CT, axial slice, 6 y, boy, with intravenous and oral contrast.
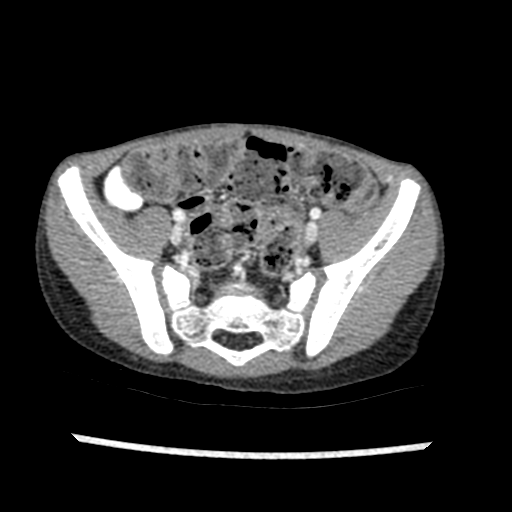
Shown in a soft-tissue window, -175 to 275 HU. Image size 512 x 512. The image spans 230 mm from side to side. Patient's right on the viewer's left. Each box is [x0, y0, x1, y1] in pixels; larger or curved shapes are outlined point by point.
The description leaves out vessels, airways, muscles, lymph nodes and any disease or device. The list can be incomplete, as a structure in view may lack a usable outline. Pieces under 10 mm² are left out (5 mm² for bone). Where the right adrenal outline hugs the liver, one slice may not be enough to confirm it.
Structures:
- Small bowel: outline 224,136 237,136 241,140 222,187 230,197 252,203 263,216 263,227 255,245 239,252 229,264 215,270 203,270 195,265 184,246 187,218 182,210 175,205 148,199 130,182 121,161 132,149 151,142
- Large bowel: outline 117,164 120,165 123,171 126,183 133,190 141,194 144,198 142,205 136,210 122,211 117,209 112,206 104,196 103,184 106,174 113,166; outline 247,135 309,149 330,148 347,153 367,167 378,186 374,202 359,211 306,203 297,256 291,266 276,277 259,270 258,253 265,228 262,209 249,199 230,194 225,188
- Bone: outline 72,166 78,168 91,209 112,241 124,253 153,263 151,274 163,315 164,329 172,345 169,353 158,353 146,343 125,284 117,278 111,262 72,217 58,185 58,178; outline 166,268 187,280 188,298 197,307 206,306 213,299 249,297 275,310 284,308 290,300 290,286 308,274 312,281 300,312 304,328 299,339 288,350 265,349 238,364 203,344 188,345 172,327 170,298 164,285 with a hole 216,327 236,332 256,329 267,342 245,352 227,350 211,340 211,331; outline 407,178 420,188 405,229 365,275 359,284 361,289 353,293 327,344 316,354 308,355 306,344 311,315 320,290 328,279 324,268 349,258 369,241 388,215 398,195 400,182
- Body surface (skin): outline 220,122 288,127 324,134 407,164 427,181 441,215 444,269 429,326 414,353 401,366 380,377 316,393 280,395 231,391 126,369 84,348 57,323 38,281 35,233 44,191 58,165 74,154 140,136